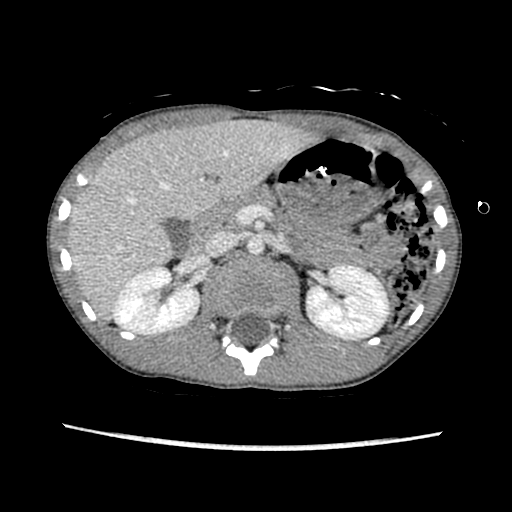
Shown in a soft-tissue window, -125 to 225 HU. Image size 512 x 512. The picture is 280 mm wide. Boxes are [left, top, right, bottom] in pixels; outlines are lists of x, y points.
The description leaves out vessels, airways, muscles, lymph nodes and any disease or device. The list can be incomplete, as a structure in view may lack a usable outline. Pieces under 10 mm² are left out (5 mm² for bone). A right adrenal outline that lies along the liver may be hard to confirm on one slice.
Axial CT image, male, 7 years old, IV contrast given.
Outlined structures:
| Organ or tissue | Where |
|---|---|
| Liver | outline 230,120 276,122 315,132 321,137 294,151 245,191 204,213 190,220 166,216 162,220 162,228 173,248 173,255 163,263 144,267 129,276 113,299 109,320 105,320 82,291 70,256 68,224 78,195 96,170 132,140 169,128 |
| Right kidney | outline 155,266 162,266 169,271 170,280 167,288 170,291 180,284 189,284 197,290 199,294 197,311 187,324 170,331 151,335 128,331 114,319 113,307 116,297 135,274 |
| Gallbladder | outline 169,219 178,220 186,225 187,234 183,238 174,238 169,235 165,227 165,222 |
| Duodenum | [190, 216, 209, 236] |
| Pancreas | outline 261,184 265,184 272,191 274,197 273,208 268,208 256,204 244,205 234,212 233,215 237,223 237,226 235,228 225,229 218,227 214,224 209,215 212,210 |
| Spinal canal | outline 248,317 261,318 268,323 270,329 269,334 262,342 253,345 246,345 239,341 236,334 236,328 243,319 |
| Small intestine | outline 279,207 293,216 313,221 373,222 397,245 397,261 380,275 350,263 336,263 321,268 302,265 290,256 285,236 272,228 |
| Stomach | outline 329,138 356,142 371,156 379,195 375,208 367,216 353,219 310,218 285,208 276,195 274,177 278,168 302,148 |
| Left kidney | outline 341,265 355,266 372,274 381,283 388,298 389,312 385,323 379,330 361,339 342,339 325,332 313,323 306,311 306,297 311,286 328,270 |
| Large intestine | outline 382,150 395,154 408,168 429,206 435,227 435,253 425,288 409,314 393,329 388,327 392,305 388,281 398,265 401,249 398,241 375,219 382,198 376,155 |
| Bones | [58, 200, 70, 219]; [60, 249, 71, 269]; [77, 175, 86, 185]; [82, 302, 95, 320]; [121, 331, 133, 339]; outline 225,337 229,339 229,342 231,344 232,343 236,347 241,347 249,353 253,352 265,344 269,344 274,338 276,340 276,344 271,346 273,350 272,354 264,356 260,360 255,373 252,375 248,375 244,373 244,367 240,360 226,353 227,346 223,344 223,339; [409, 304, 423, 324]; [422, 181, 431, 192]; [434, 206, 447, 226]; [436, 250, 445, 271] |
| Skin surface | outline 181,103 220,103 248,109 324,109 352,114 398,135 438,173 451,199 461,231 459,272 451,296 437,320 385,370 360,385 337,390 214,389 130,373 102,353 79,327 62,301 48,265 46,229 54,196 76,162 116,124 144,110 |